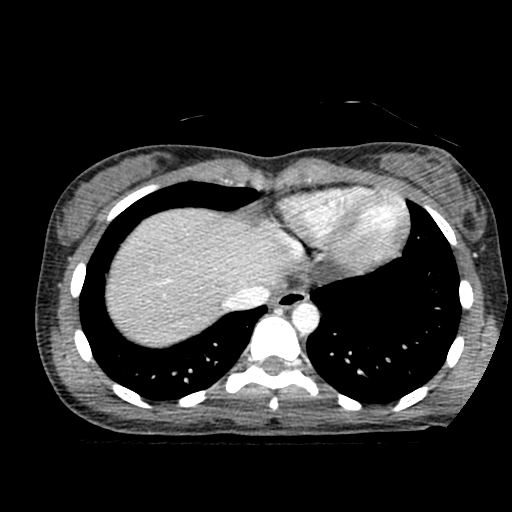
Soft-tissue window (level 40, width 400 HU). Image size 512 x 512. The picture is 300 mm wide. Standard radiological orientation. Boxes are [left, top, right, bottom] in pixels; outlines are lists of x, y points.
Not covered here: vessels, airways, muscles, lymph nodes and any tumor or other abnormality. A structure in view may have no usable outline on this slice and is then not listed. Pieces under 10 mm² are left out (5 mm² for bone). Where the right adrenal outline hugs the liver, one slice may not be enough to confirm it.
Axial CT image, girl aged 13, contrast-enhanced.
Structures:
[{"structure": "spinal canal", "location": ["[262, 355, 283, 375]"]},
{"structure": "right lung", "location": ["outline 184,182 250,188 256,196 231,209 181,205 142,217 117,244 103,272 103,308 112,327 126,343 160,351 199,336 229,314 260,307 264,311 255,320 237,358 212,383 199,389 189,387 187,393 176,397 154,398 115,380 100,365 84,332 80,296 88,264 116,218 142,198 with a hole 188,367 194,372 187,387 181,379 187,374"]},
{"structure": "left lung", "location": ["outline 410,203 429,215 449,246 457,270 459,320 442,363 427,380 395,399 362,401 327,381 308,354 308,338 326,323 327,317 311,296 318,289 368,277 400,258 412,231 with a hole 349,349 353,352 350,365 343,361 with a hole 358,366 369,376 369,379 355,373"]},
{"structure": "heart", "location": ["outline 271,227 279,228 299,242 305,252 306,259 301,263 294,263 291,261 290,250 276,240 270,229", "outline 349,186 387,189 404,201 409,215 401,253 364,273 347,273 332,266 324,249 309,244 291,230 277,203 293,194"]},
{"structure": "esophagus", "location": ["[275, 291, 307, 308]"]},
{"structure": "right breast", "location": ["outline 154,150 176,153 180,164 170,171 134,185 106,204 74,245 67,247 58,241 56,216 81,181 126,156"]},
{"structure": "left breast", "location": ["outline 420,148 447,153 484,201 488,220 485,233 479,242 469,243 441,204 428,191 379,166 380,157 385,152 408,152"]},
{"structure": "liver", "location": ["outline 180,208 241,214 266,226 273,239 288,250 288,260 295,269 273,288 259,282 237,287 219,302 217,306 222,313 215,320 180,341 163,346 136,343 119,330 109,312 106,302 109,269 125,240 142,221 157,213"]},
{"structure": "bones", "location": ["[70, 263, 85, 296]", "outline 77,330 82,332 89,345 91,356 87,361 82,358 75,344 74,336", "outline 151,185 154,185 156,187 153,190 136,199 111,219 109,220 107,218 110,211 118,202 130,194 146,186", "outline 115,384 122,386 137,394 140,400 148,407 136,405 120,397 113,389 113,386", "[180, 391, 204, 406]", "outline 253,365 261,368 271,376 276,376 283,371 291,371 295,369 299,370 304,376 308,377 315,384 317,393 312,395 304,387 295,384 290,384 282,388 271,388 255,382 246,383 235,392 229,392 226,390 226,383 232,374 240,374", "[249, 316, 300, 365]", "[270, 398, 277, 409]", "[338, 395, 360, 410]", "outline 422,387 425,387 427,389 425,395 421,399 400,410 394,409 404,396", "outline 426,206 428,206 438,213 450,226 455,236 456,242 454,244 452,244 445,236 425,207", "[447, 337, 464, 366]", "[459, 281, 473, 307]"]},
{"structure": "skin surface", "location": ["outline 382,141 428,144 452,154 483,189 497,223 507,285 503,321 477,384 446,425 397,431 362,429 356,433 337,434 147,434 89,423 58,398 38,354 34,306 50,215 63,190 83,170 117,152 152,144 193,144 275,156 303,148"]}]